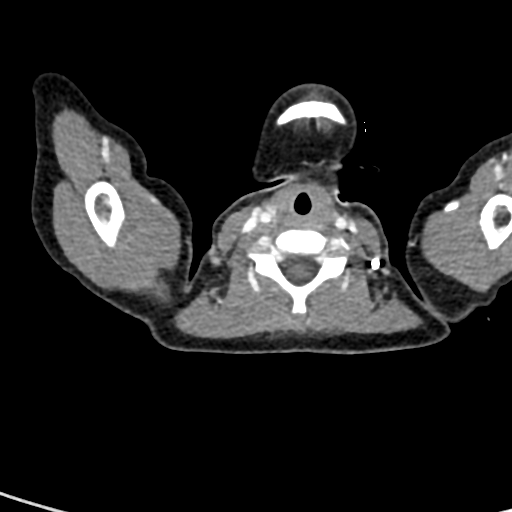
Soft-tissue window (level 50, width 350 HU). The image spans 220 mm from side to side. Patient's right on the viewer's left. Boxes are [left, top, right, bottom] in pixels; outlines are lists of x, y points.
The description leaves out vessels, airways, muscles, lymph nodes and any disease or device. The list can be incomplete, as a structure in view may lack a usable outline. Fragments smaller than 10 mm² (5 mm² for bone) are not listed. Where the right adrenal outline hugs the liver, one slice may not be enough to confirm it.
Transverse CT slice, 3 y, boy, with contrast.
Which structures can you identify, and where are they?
The spinal canal is at outline 292,256 306,256 317,264 318,267 316,274 311,280 303,285 296,285 289,281 281,270 282,263. Esophagus at [285, 217, 323, 228]. The bones are at outline 98,182 105,182 112,186 118,195 123,210 124,216 118,228 115,241 111,246 108,245 97,232 85,206 85,196 88,190; outline 271,247 273,247 280,256 280,258 275,262 282,275 289,283 297,287 309,283 318,274 323,263 323,261 318,258 322,256 344,257 346,260 342,271 337,276 325,279 306,295 304,299 305,311 302,313 294,312 292,310 294,299 291,294 271,277 256,271 256,262 249,255 251,253 269,254 272,251; outline 288,230 311,230 319,233 326,240 323,247 316,253 291,252 287,250 281,250 277,246 276,240 280,234; outline 310,101 332,104 339,112 343,121 337,121 325,116 302,116 290,119 283,123 278,122 280,116 290,107 302,102; outline 500,194 510,197 510,233 497,247 490,248 480,224 481,213 488,201 492,197. Skin surface: outline 47,74 57,74 70,80 106,117 136,141 150,168 185,201 201,232 251,186 265,117 276,99 295,86 309,83 328,86 339,92 351,106 355,117 355,136 343,170 343,187 353,199 373,212 396,244 403,238 416,208 425,197 449,181 481,147 510,134 510,286 484,308 457,323 441,339 422,347 364,354 230,354 170,348 65,271 50,256 37,234 31,212 35,163 33,91 36,82.